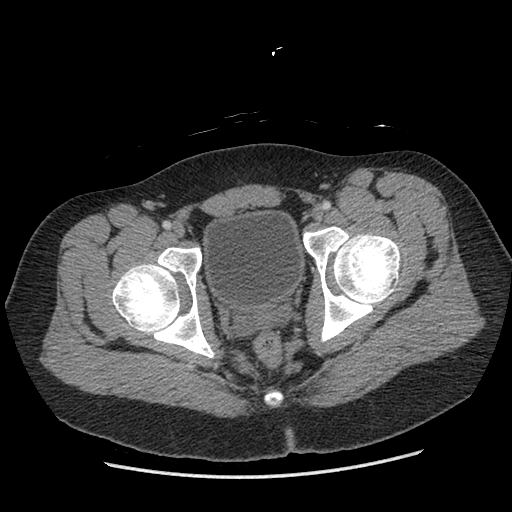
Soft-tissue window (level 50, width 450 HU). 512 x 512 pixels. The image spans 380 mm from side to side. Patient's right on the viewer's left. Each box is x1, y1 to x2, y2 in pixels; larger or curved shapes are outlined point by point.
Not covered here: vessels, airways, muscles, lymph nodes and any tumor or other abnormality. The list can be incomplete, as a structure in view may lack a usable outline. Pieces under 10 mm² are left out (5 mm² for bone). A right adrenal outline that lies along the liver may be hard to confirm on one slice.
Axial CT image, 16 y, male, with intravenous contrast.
Outlined structures:
- Right femoral head: outline [140, 264, 151, 264, 164, 269, 175, 280, 178, 289, 179, 305, 175, 317, 156, 331, 143, 331, 130, 326, 114, 303, 116, 285, 129, 270]
- Urinary bladder: outline [270, 211, 286, 215, 295, 228, 302, 256, 299, 278, 287, 294, 271, 303, 254, 307, 225, 303, 213, 291, 206, 273, 206, 233, 218, 220]
- Rectum: x1=254 y1=330 x2=282 y2=366
- Left femoral head: outline [361, 235, 386, 238, 395, 244, 398, 251, 397, 283, 388, 295, 376, 302, 364, 302, 348, 295, 338, 284, 334, 273, 336, 255, 341, 246, 351, 238]
- Other bones: outline [169, 248, 197, 248, 201, 253, 201, 262, 195, 274, 195, 300, 201, 330, 212, 352, 211, 356, 194, 352, 181, 345, 161, 341, 154, 336, 157, 331, 173, 321, 180, 305, 176, 280, 158, 264, 159, 256]; x1=268 y1=392 x2=280 y2=398; outline [331, 227, 339, 228, 349, 237, 335, 255, 333, 273, 337, 284, 351, 298, 369, 303, 371, 310, 333, 337, 324, 340, 322, 329, 325, 305, 322, 283, 316, 260, 304, 245, 304, 235, 307, 232]
- Skin surface: outline [249, 144, 288, 144, 338, 156, 409, 150, 434, 158, 469, 187, 511, 255, 509, 297, 493, 349, 475, 386, 463, 401, 441, 415, 411, 431, 367, 447, 319, 455, 289, 455, 232, 466, 149, 455, 72, 428, 54, 412, 32, 379, 18, 349, 6, 309, 8, 293, 31, 236, 54, 209, 76, 196, 133, 184, 197, 154]